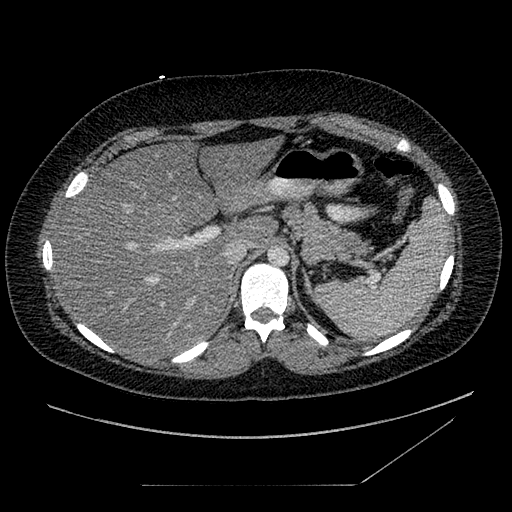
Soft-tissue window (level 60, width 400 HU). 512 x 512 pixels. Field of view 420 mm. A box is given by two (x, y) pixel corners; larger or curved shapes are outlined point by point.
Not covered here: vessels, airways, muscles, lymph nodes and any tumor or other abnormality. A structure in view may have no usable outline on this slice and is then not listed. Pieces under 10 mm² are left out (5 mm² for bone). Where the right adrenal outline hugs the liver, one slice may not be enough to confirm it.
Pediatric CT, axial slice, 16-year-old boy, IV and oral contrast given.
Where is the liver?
Outline (281, 133) (283, 141) (259, 177) (266, 201) (246, 210) (247, 216) (271, 216) (277, 225) (269, 241) (260, 247) (247, 248) (231, 272) (225, 309) (207, 338) (168, 357) (136, 360) (110, 347) (69, 310) (52, 276) (52, 230) (64, 204) (77, 196) (96, 172) (130, 151) (153, 144) (177, 141) (196, 141) (201, 146) (235, 144) (263, 140).
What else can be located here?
Spinal canal: (253, 307)-(272, 322)
Spleen: outline (429, 194) (441, 204) (449, 229) (448, 254) (429, 294) (404, 324) (387, 335) (364, 339) (345, 333) (318, 303) (313, 288) (335, 280) (348, 280) (370, 288) (377, 285) (404, 250) (420, 220) (423, 200)
Stomach: outline (295, 147) (317, 152) (329, 148) (345, 148) (361, 160) (364, 167) (363, 176) (355, 187) (339, 195) (312, 194) (295, 202) (278, 199) (270, 190) (270, 175) (282, 155)
Pancreas: outline (301, 201) (307, 201) (320, 219) (362, 235) (370, 244) (369, 250) (358, 256) (340, 256) (323, 251) (302, 239) (291, 229) (285, 217) (285, 211) (290, 206)
Small intestine: (326, 201)-(379, 224)
Large intestine: outline (378, 153) (409, 158) (412, 160) (414, 165) (412, 177) (413, 194) (405, 217) (399, 225) (394, 223) (392, 220) (397, 206) (396, 189) (392, 185) (386, 183) (379, 176) (371, 163) (372, 155)
Left adrenal gland: (301, 267)-(311, 294)
Skeleton: (42, 242)-(51, 268); outline (80, 173) (85, 174) (87, 177) (85, 184) (74, 195) (67, 196) (66, 192) (69, 186) (75, 177); outline (80, 324) (90, 330) (111, 350) (109, 351) (104, 349) (89, 340) (79, 330) (78, 325); outline (202, 342) (205, 344) (205, 348) (195, 357) (183, 362) (174, 361) (174, 358); (242, 264)-(287, 340); outline (309, 326) (313, 326) (325, 337) (327, 342) (324, 345) (319, 343) (308, 333) (307, 330); outline (405, 330) (408, 330) (409, 334) (405, 339) (398, 344) (383, 351) (372, 354) (367, 353) (383, 341); (398, 140)-(408, 150); (438, 185)-(453, 213); outline (451, 256) (453, 258) (451, 272) (447, 282) (443, 287) (441, 287) (440, 275) (446, 261)
Outer skin contour: outline (287, 68) (341, 72) (372, 80) (404, 94) (434, 117) (478, 166) (499, 213) (501, 261) (491, 304) (472, 337) (439, 363) (384, 385) (343, 395) (276, 403) (193, 403) (142, 397) (72, 373) (42, 356) (28, 342) (14, 316) (6, 284) (4, 248) (16, 203) (34, 171) (57, 142) (101, 102) (159, 78) (243, 74)